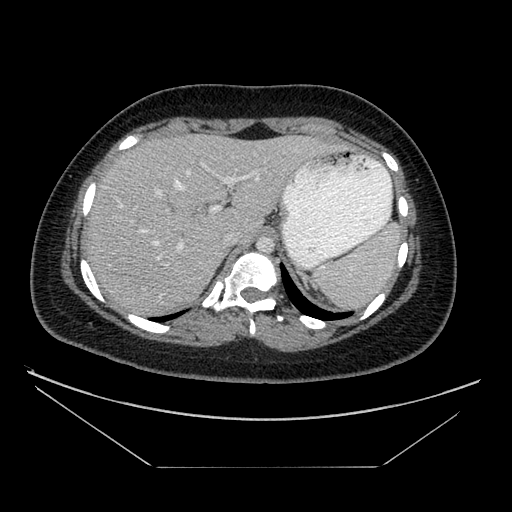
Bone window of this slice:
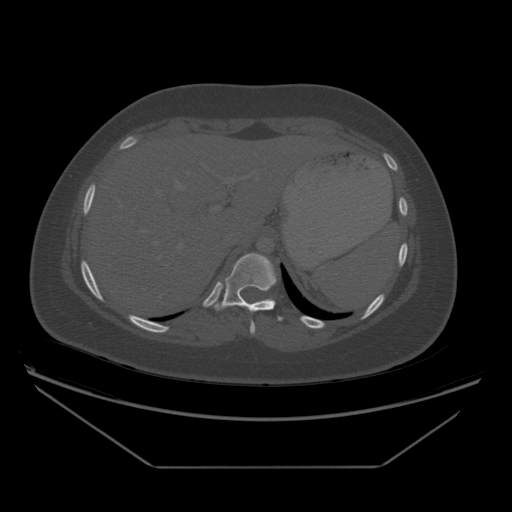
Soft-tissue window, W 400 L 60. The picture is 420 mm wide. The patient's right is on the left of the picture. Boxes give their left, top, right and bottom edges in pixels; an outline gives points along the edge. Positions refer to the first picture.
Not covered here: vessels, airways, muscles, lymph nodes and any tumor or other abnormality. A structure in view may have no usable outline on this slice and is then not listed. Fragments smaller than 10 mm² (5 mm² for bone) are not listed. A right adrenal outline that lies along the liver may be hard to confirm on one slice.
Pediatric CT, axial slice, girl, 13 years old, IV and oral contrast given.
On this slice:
- Spinal canal: left=241, top=287, right=261, bottom=301
- Left lung: outline (283, 271) (287, 273) (301, 295) (309, 302) (322, 310) (334, 314) (342, 314) (343, 316) (338, 319) (319, 319) (317, 317) (313, 317) (311, 315) (303, 313) (291, 301) (286, 292) (282, 280)
- Liver: outline (194, 133) (247, 141) (297, 134) (348, 147) (319, 153) (302, 161) (285, 180) (275, 206) (263, 223) (228, 250) (190, 304) (165, 315) (136, 315) (115, 304) (94, 274) (87, 254) (89, 214) (104, 174) (124, 153) (153, 138)
- Spleen: outline (392, 221) (399, 225) (400, 237) (395, 260) (385, 284) (360, 307) (346, 309) (336, 305) (320, 289) (312, 276) (313, 271) (327, 262) (348, 254)
- Stomach: outline (346, 150) (368, 154) (387, 170) (392, 184) (389, 219) (374, 234) (347, 251) (309, 268) (297, 267) (289, 259) (280, 236) (282, 190) (290, 176) (306, 161) (322, 154)
- Left adrenal gland: outline (295, 270) (301, 270) (308, 274) (313, 279) (317, 289) (315, 289) (308, 283) (307, 284) (309, 289) (307, 290)
- Skeleton: outline (83, 260) (89, 266) (103, 300) (96, 297) (86, 285) (81, 271) (81, 263); outline (92, 184) (94, 184) (96, 188) (94, 197) (88, 212) (84, 214) (83, 199) (86, 191); left=119, top=136, right=137, bottom=149; outline (131, 314) (151, 322) (161, 324) (163, 326) (168, 326) (168, 328) (164, 332) (148, 331) (130, 321) (129, 316); outline (252, 252) (264, 255) (270, 261) (276, 281) (264, 291) (249, 285) (239, 293) (248, 303) (263, 299) (272, 299) (275, 302) (273, 308) (251, 312) (240, 305) (225, 306) (219, 309) (216, 309) (212, 304) (204, 306) (204, 300) (218, 281) (223, 284) (217, 298) (217, 303) (219, 305) (221, 303) (226, 288) (224, 279) (231, 273) (233, 265) (242, 256); left=250, top=321, right=255, bottom=333; left=300, top=316, right=324, bottom=328; outline (380, 294) (384, 295) (384, 299) (380, 305) (368, 316) (361, 319) (370, 303); outline (384, 153) (391, 156) (395, 161) (397, 164) (396, 170) (390, 168) (386, 163) (383, 156); left=397, top=243, right=408, bottom=266; left=398, top=197, right=408, bottom=215
- Outer skin contour: outline (190, 84) (318, 84) (339, 88) (381, 109) (409, 135) (425, 158) (445, 203) (457, 262) (455, 295) (449, 316) (427, 348) (411, 359) (362, 377) (299, 385) (228, 385) (140, 371) (67, 345) (42, 326) (30, 294) (30, 263) (40, 218) (62, 173) (85, 143) (120, 111) (155, 92)